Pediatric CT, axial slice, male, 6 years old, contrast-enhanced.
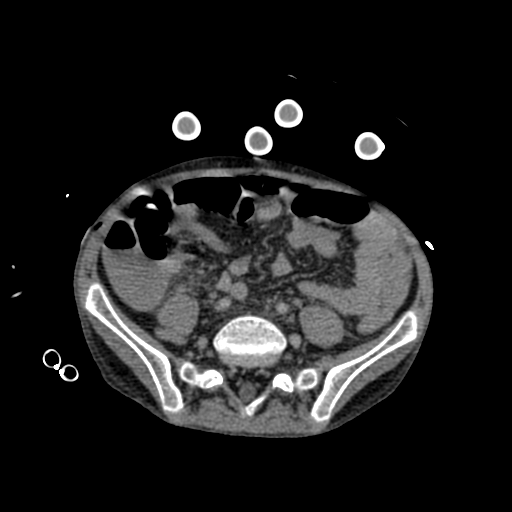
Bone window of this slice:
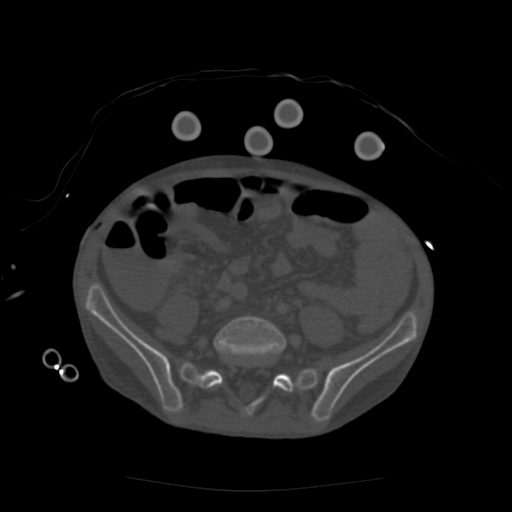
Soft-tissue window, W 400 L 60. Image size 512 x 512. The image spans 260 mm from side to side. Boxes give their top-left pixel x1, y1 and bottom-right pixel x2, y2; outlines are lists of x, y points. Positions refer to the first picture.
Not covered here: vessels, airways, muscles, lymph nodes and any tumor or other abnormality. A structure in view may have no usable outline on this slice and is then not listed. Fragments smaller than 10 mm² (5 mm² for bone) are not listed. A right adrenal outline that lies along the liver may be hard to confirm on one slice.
Structures:
[{"structure": "large intestine", "location": ["outline [240, 174, 276, 176, 356, 194, 369, 202, 371, 210, 358, 223, 332, 227, 292, 215, 280, 197, 271, 197, 257, 203, 250, 225, 240, 229, 224, 217, 192, 203, 176, 205, 170, 231, 185, 247, 179, 272, 164, 300, 154, 310, 137, 312, 125, 305, 108, 283, 101, 249, 108, 230, 127, 203, 147, 188, 173, 184, 184, 178]", "outline [371, 314, 384, 315, 387, 316, 389, 319, 381, 328, 373, 333, 366, 335, 358, 334, 356, 331, 356, 325, 358, 321, 362, 317]"], "area": "about 38.6 cm² on this slice"},
{"structure": "small intestine", "location": ["outline [185, 205, 191, 205, 196, 209, 197, 214, 195, 220, 213, 231, 227, 245, 230, 250, 229, 252, 223, 253, 212, 249, 200, 238, 187, 230, 182, 230, 179, 232, 172, 231, 172, 225, 174, 222, 176, 209, 179, 206]", "outline [243, 255, 252, 256, 242, 276, 242, 280, 247, 285, 247, 295, 243, 299, 237, 299, 224, 291, 216, 289, 214, 285, 219, 279, 225, 267, 234, 259]", "outline [274, 198, 278, 198, 280, 200, 280, 214, 271, 219, 257, 219, 256, 209, 258, 204, 260, 202]", "x1=271 y1=251 x2=291 y2=276", "outline [292, 217, 339, 232, 335, 256, 331, 258, 322, 257, 315, 251, 310, 243, 298, 248, 292, 247, 289, 244, 287, 238, 288, 233, 292, 229]", "outline [372, 211, 389, 219, 405, 241, 413, 264, 411, 283, 391, 316, 381, 312, 344, 316, 325, 301, 305, 295, 298, 284, 304, 280, 316, 280, 339, 288, 353, 288, 356, 284, 355, 249, 360, 242, 353, 235, 352, 227, 364, 221]"], "area": "about 26.9 cm² on this slice"},
{"structure": "skeleton", "location": ["outline [94, 284, 102, 287, 104, 295, 120, 320, 140, 339, 167, 358, 170, 365, 171, 380, 181, 397, 182, 406, 176, 411, 164, 408, 165, 404, 161, 400, 150, 370, 138, 353, 85, 306, 88, 291]", "outline [183, 362, 189, 362, 193, 364, 201, 373, 204, 373, 208, 370, 215, 370, 221, 375, 222, 380, 224, 380, 224, 382, 218, 387, 214, 385, 211, 387, 201, 387, 198, 385, 192, 385, 180, 374, 179, 370]", "outline [244, 317, 260, 318, 273, 325, 285, 340, 283, 348, 279, 351, 268, 351, 262, 354, 238, 354, 232, 353, 229, 350, 219, 350, 214, 342, 221, 330, 233, 320]", "outline [307, 367, 315, 368, 316, 382, 313, 386, 306, 388, 294, 387, 291, 391, 284, 390, 277, 386, 269, 394, 268, 397, 261, 402, 259, 407, 252, 414, 246, 416, 244, 411, 245, 407, 256, 400, 266, 388, 272, 384, 274, 378, 278, 374, 286, 374, 289, 376, 292, 383, 295, 385, 298, 379, 299, 372, 303, 368]", "outline [409, 312, 412, 312, 416, 318, 416, 336, 380, 356, 356, 374, 336, 400, 330, 415, 326, 419, 316, 421, 311, 415, 312, 409, 324, 388, 325, 379, 329, 371, 333, 367, 354, 360, 370, 351, 386, 338, 404, 315]"]},
{"structure": "outer skin contour", "location": ["outline [226, 155, 292, 162, 367, 195, 406, 224, 427, 257, 433, 285, 431, 313, 411, 366, 388, 396, 330, 431, 305, 437, 264, 438, 218, 434, 173, 425, 113, 388, 101, 375, 86, 344, 74, 297, 74, 269, 81, 242, 88, 230, 119, 196, 143, 179, 193, 158]"]}]